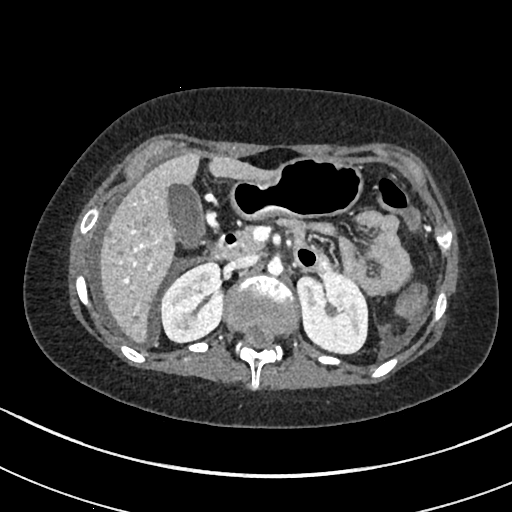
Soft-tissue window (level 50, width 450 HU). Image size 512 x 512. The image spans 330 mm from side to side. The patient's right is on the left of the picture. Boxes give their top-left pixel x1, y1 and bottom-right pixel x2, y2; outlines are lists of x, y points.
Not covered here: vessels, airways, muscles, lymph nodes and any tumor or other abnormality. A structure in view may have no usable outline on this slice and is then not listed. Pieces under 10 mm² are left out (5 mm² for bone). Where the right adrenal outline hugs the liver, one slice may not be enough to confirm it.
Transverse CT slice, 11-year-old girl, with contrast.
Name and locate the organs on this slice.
Vertebral canal at x1=250 y1=326 x2=271 y2=348. The liver is at outline [187, 153, 198, 154, 198, 165, 191, 181, 173, 181, 166, 187, 165, 209, 174, 238, 174, 254, 149, 305, 147, 336, 140, 344, 121, 329, 105, 298, 101, 273, 104, 234, 116, 209, 144, 176, 164, 162]; x1=209 y1=156 x2=276 y2=180; area 43.4 cm². Gallbladder: x1=167 y1=182 x2=205 y2=250; area 8.3 cm². The stomach is at outline [299, 157, 322, 158, 355, 166, 362, 176, 363, 188, 354, 205, 341, 214, 311, 218, 271, 216, 247, 220, 233, 210, 229, 195, 234, 184, 268, 182, 274, 178, 279, 167]; area 26.1 cm². Pancreas at outline [251, 224, 255, 225, 252, 232, 252, 237, 255, 240, 264, 241, 265, 245, 261, 249, 255, 251, 245, 251, 242, 249, 241, 246, 241, 237, 244, 228]; area 1.7 cm². Duodenum at x1=215 y1=230 x2=240 y2=260; x1=294 y1=246 x2=332 y2=271; area 5.8 cm². Small bowel: outline [372, 210, 383, 216, 397, 216, 399, 223, 396, 231, 401, 245, 409, 254, 413, 269, 408, 283, 390, 295, 367, 294, 343, 271, 337, 237, 306, 229, 304, 242, 294, 248, 293, 232, 276, 223, 279, 218, 306, 223, 330, 223, 352, 242, 358, 258, 380, 230, 354, 223, 352, 219, 361, 212]; area 20.2 cm². Large bowel at outline [381, 176, 390, 177, 407, 193, 410, 204, 416, 208, 420, 214, 420, 228, 418, 231, 410, 229, 406, 221, 400, 214, 389, 211, 380, 206, 377, 200, 376, 191, 377, 180]; x1=395 y1=283 x2=428 y2=321; area 9.3 cm². The right kidney is at outline [209, 262, 215, 262, 219, 266, 217, 290, 222, 297, 219, 323, 210, 332, 197, 339, 186, 342, 173, 341, 167, 336, 162, 324, 162, 298, 179, 276, 196, 266]; area 15.9 cm². Left kidney at outline [323, 273, 345, 276, 358, 287, 365, 300, 367, 334, 362, 346, 353, 353, 342, 354, 324, 349, 312, 341, 304, 329, 296, 284, 303, 276, 321, 282, 320, 275]; area 19.1 cm². Bone: x1=76 y1=277 x2=87 y2=302; x1=80 y1=210 x2=97 y2=232; x1=122 y1=346 x2=143 y2=361; x1=190 y1=342 x2=207 y2=351; outline [239, 346, 250, 348, 256, 352, 261, 352, 264, 350, 273, 350, 276, 347, 279, 347, 281, 349, 281, 356, 278, 359, 267, 362, 261, 367, 259, 372, 259, 382, 256, 386, 252, 384, 252, 369, 250, 365, 240, 356, 238, 349]; outline [255, 276, 267, 276, 274, 278, 282, 283, 289, 290, 291, 296, 281, 301, 275, 300, 267, 295, 260, 293, 251, 285, 245, 288, 241, 288, 241, 284, 246, 279]; x1=319 y1=356 x2=338 y2=363; x1=374 y1=360 x2=395 y2=377; x1=436 y1=295 x2=445 y2=317; x1=437 y1=232 x2=451 y2=247. Body surface (skin) at outline [216, 86, 304, 88, 375, 98, 413, 114, 448, 144, 465, 172, 479, 208, 491, 246, 499, 297, 493, 342, 485, 359, 470, 377, 433, 399, 365, 421, 303, 429, 248, 429, 181, 421, 137, 409, 76, 381, 46, 356, 28, 325, 23, 286, 32, 238, 52, 196, 87, 148, 123, 114, 159, 96].